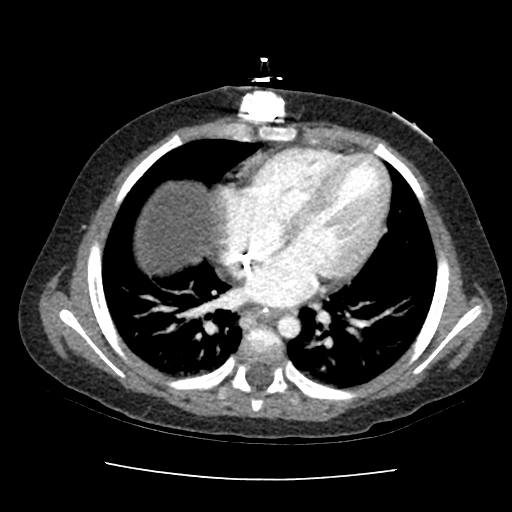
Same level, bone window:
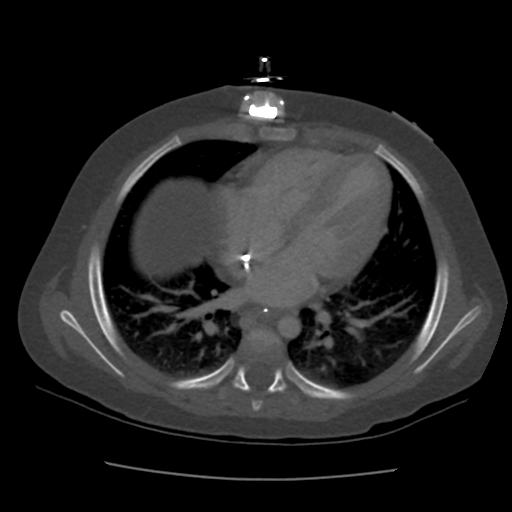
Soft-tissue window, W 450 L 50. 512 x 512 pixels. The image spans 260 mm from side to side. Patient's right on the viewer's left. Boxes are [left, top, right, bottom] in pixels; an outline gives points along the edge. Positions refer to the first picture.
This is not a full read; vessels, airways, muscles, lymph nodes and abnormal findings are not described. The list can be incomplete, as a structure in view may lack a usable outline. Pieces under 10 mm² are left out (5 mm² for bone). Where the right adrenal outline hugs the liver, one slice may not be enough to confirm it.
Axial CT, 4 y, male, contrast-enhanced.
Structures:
Vertebral canal: [249, 366, 269, 384]
Right lung: outline 198,140 229,140 253,144 256,148 215,181 187,176 167,177 157,183 133,216 129,252 133,268 161,292 174,296 190,294 199,300 191,272 191,278 183,287 165,287 160,283 204,263 227,288 223,291 211,289 209,299 182,308 174,305 171,299 163,300 149,291 133,293 123,285 120,287 151,304 145,311 132,313 134,320 139,322 140,318 150,314 164,314 170,320 148,335 146,340 175,334 193,320 201,326 189,334 191,342 199,343 204,336 227,338 231,326 238,328 241,336 233,351 223,349 218,341 211,351 216,360 210,365 201,363 206,353 205,345 188,362 173,364 165,358 160,362 155,357 141,355 124,338 104,290 104,251 114,221 134,185 163,156; [215, 310, 229, 326]
Left lung: [310, 350, 322, 366]; [329, 294, 343, 309]; outline 390,168 407,183 421,209 435,258 433,292 417,332 401,352 393,355 392,362 366,381 344,385 338,383 332,374 340,369 339,358 333,354 336,344 331,326 333,322 339,319 345,324 343,329 357,344 353,358 364,366 363,351 368,344 365,331 375,330 376,323 385,318 387,323 391,318 406,318 408,310 415,305 413,303 397,311 410,300 412,296 409,295 375,315 362,317 360,309 373,305 378,299 358,299 355,304 346,301 352,296 350,288 355,278 388,233 394,187
Heart: outline 292,142 330,144 372,154 389,175 391,193 381,233 361,267 345,283 319,299 294,307 276,308 249,298 223,266 217,246 214,202 219,185 236,174 252,157 274,146
Esophagus: outline 256,307 268,307 276,310 278,313 277,323 275,325 265,325 257,323 254,320 253,316 253,311
Bone: outline 63,309 72,313 86,335 107,359 123,374 123,376 116,373 77,331 61,319 59,313; outline 95,245 97,245 99,249 100,275 105,304 115,331 117,344 123,355 114,349 102,332 91,304 87,274 91,249; outline 176,135 181,143 172,147 157,158 134,182 122,198 119,201 117,201 118,194 124,182 136,167 150,154; outline 230,358 234,360 231,370 215,385 207,388 177,389 170,384 172,382 176,382 179,380 199,377 211,373 221,367; [232, 366, 250, 391]; outline 256,329 265,330 272,333 279,340 279,343 278,344 274,342 270,345 267,345 265,348 263,344 259,343 257,344 257,347 252,345 252,342 247,337 252,330; [252, 400, 262, 410]; [260, 127, 294, 140]; [267, 368, 286, 392]; outline 288,362 290,362 291,365 307,379 335,390 347,392 352,396 346,399 326,399 312,397 304,393 287,376 286,366; outline 379,144 381,144 410,171 422,191 422,198 420,198 417,195 408,181 392,164 374,152 374,150; outline 442,261 445,261 448,268 448,289 445,303 443,305 442,314 429,342 421,353 415,359 412,360 412,357 415,352 415,344 430,310 436,288 438,269; outline 476,306 479,306 480,311 475,318 454,335 419,372 415,373 414,370 431,355 459,320
Body surface (skin): outline 250,84 338,96 392,112 420,128 450,161 473,203 507,296 489,358 470,385 406,417 354,435 253,439 194,433 132,419 66,387 32,358 19,328 22,292 70,189 92,154 118,129 154,108 215,88